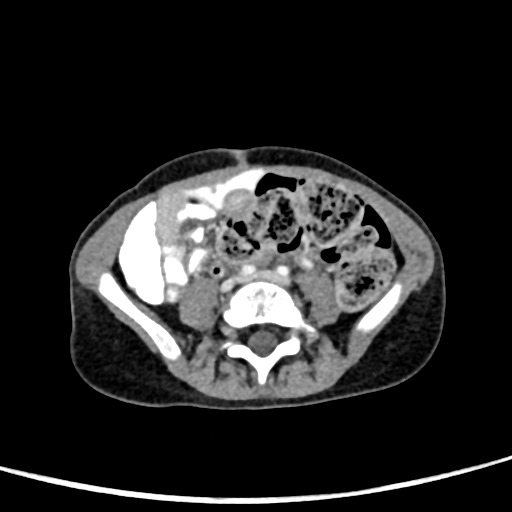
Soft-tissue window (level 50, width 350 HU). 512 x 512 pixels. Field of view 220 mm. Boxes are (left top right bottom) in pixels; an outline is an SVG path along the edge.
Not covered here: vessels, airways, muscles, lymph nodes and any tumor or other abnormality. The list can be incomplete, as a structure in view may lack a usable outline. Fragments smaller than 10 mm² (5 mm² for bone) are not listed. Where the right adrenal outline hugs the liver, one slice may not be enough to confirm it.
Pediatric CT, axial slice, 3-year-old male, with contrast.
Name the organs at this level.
Small intestine and large intestine.
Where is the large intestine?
Outline M153 199L157 206L156 230L162 255L161 270L165 282L164 298L158 305L146 303L128 288L120 269L118 255L119 243L128 223L145 204Z; (203 260 225 277); outline M268 170L335 182L363 196L376 207L391 232L395 272L375 300L354 312L342 309L335 298L333 273L318 256L315 247L285 255L270 251L236 264L221 257L216 239L225 218H245L248 215L254 202V184Z.
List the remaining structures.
- Small intestine: outline M255 165L265 169L252 185L249 210L243 217L227 214L205 222L204 244H212L214 249L197 265L179 299L174 304L168 303L158 233L159 197L167 192L208 184Z; (293 249 317 264)
- Bones: outline M104 274L110 275L131 303L169 334L179 349V353L175 358H170L163 354L152 337L139 323L100 292V280Z; outline M259 282L276 286L290 297L302 321L315 329L317 337L313 341H308L299 327L285 326L271 321L254 322L236 327L226 321L224 313L230 309L231 299L243 287Z; outline M293 337L298 340L299 349L294 354L282 355L269 369L263 383H261L258 380V372L249 361L243 357L230 356L227 352L231 345H242L247 347L257 356L264 358L268 356L278 345L290 340Z; outline M396 284L400 286V289L397 301L393 307L373 327L369 329L359 328L358 325L364 316Z
- Skin surface: outline M258 146L301 148L333 157L381 185L423 220L439 247L445 278L444 320L433 353L417 372L391 387L295 407L239 410L150 407L127 403L99 392L76 370L69 346V267L80 235L112 200L165 162L199 150Z